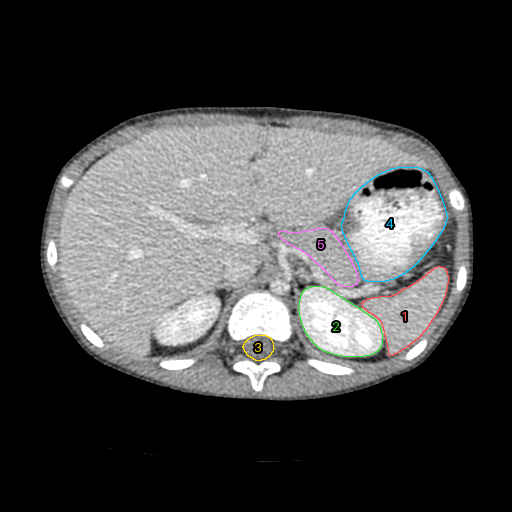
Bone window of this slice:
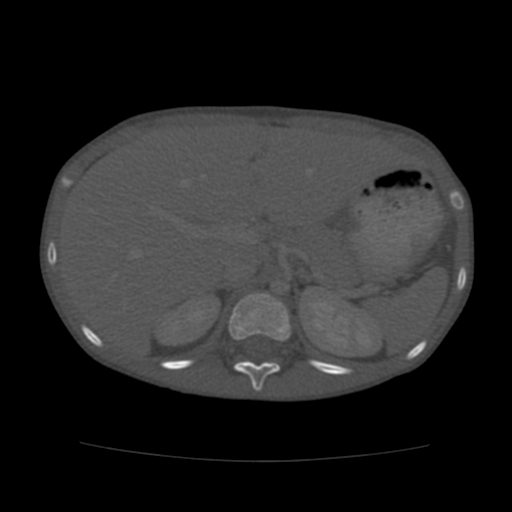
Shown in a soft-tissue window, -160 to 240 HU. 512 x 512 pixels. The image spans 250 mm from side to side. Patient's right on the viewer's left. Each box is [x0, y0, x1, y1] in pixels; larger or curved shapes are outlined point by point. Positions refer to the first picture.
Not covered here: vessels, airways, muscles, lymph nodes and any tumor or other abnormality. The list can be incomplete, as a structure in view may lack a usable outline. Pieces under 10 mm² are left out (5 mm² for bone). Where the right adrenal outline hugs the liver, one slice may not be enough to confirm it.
Axial CT image, 8 y, female, contrast-enhanced.
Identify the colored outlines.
1: spleen
2: left kidney
3: vertebral canal
4: stomach
5: pancreas
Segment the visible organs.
The liver is at outline 206,124 346,132 393,144 421,163 395,165 376,172 332,210 304,227 280,225 261,215 213,227 192,226 190,231 196,237 220,242 227,247 228,255 221,275 212,288 182,297 165,308 151,326 147,353 139,354 99,335 70,298 59,263 62,212 79,180 118,147 165,126; area 99.2 cm². Right kidney: [154, 295, 220, 345]; area 5.4 cm². The vertebral canal is at [242, 334, 274, 360]. The pancreas is at outline 316,228 327,228 331,230 339,240 357,272 358,280 356,284 352,286 337,284 307,254 287,243 278,235 279,231 300,232; area 5.5 cm². The left adrenal is at [295, 259, 312, 283]. Left kidney: outline 311,286 330,289 374,318 382,333 380,348 364,356 342,356 318,348 304,331 298,311 302,291; area 10.1 cm². Stomach at outline 396,167 418,167 430,174 442,198 446,222 431,247 405,273 385,281 367,281 361,277 341,223 352,195 377,174; area 21.2 cm². The spleen is at outline 437,266 444,267 448,275 445,296 437,313 417,339 397,353 389,355 381,322 364,309 361,303 372,297 393,295; area 9.2 cm². Bone: [47, 241, 56, 264]; [62, 178, 71, 185]; [81, 325, 102, 346]; [161, 359, 192, 370]; [228, 292, 290, 340]; outline 246,360 256,365 259,365 266,361 275,362 279,365 279,369 277,371 269,373 263,379 261,389 256,390 253,388 251,384 250,377 247,374 238,371 234,368 234,365 237,362; [310, 360, 351, 374]; [406, 340, 426, 359]; [449, 190, 463, 209]; [456, 267, 466, 289]. Body surface (skin): outline 197,106 274,106 364,116 413,130 439,151 463,186 470,203 473,270 463,307 438,345 420,364 370,387 341,395 303,400 239,399 187,393 137,379 101,363 77,342 50,298 40,260 44,215 58,174 85,145 129,118 158,110.